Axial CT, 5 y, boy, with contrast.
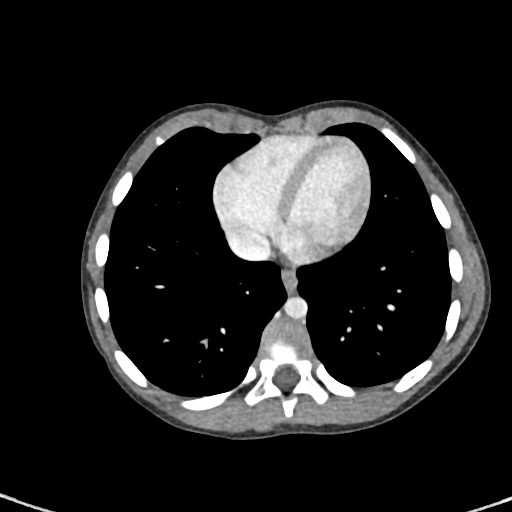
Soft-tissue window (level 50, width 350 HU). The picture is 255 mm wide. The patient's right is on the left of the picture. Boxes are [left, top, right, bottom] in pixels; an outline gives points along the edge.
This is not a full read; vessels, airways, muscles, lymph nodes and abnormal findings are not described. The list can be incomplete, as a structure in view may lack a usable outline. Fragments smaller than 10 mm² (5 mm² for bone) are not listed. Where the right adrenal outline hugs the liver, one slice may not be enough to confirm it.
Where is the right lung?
Outline 188,128 205,128 216,134 254,134 257,137 215,174 211,205 229,250 247,262 274,264 279,269 285,291 285,300 261,330 257,350 243,378 234,387 210,395 174,393 153,383 138,368 116,338 104,284 110,232 118,207 154,152.
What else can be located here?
Spinal canal: [274, 368, 299, 391]
Left lung: outline 342,124 370,126 413,167 443,231 447,251 449,304 439,340 414,367 394,379 373,385 349,385 328,372 314,350 308,330 308,301 298,290 298,271 341,254 358,238 370,209 372,173 367,157 352,138 327,131
Heart: outline 290,134 342,136 358,148 370,178 365,215 348,242 316,261 291,264 277,259 245,259 232,250 222,228 213,202 216,177 226,165 263,139
Esophagus: [281, 270, 296, 292]
Bones: [95, 235, 108, 265]; [95, 288, 108, 321]; [112, 172, 131, 204]; outline 117,351 123,353 142,374 146,384 144,386 136,383 121,368 115,357 115,353; outline 228,392 229,394 221,403 211,408 203,410 194,410 187,408 183,405 184,402 190,400 195,400; [243, 367, 255, 382]; outline 275,344 291,348 297,360 306,360 311,364 309,371 311,377 327,395 327,398 322,403 318,403 309,393 294,391 301,376 297,367 291,362 280,363 273,371 271,382 279,390 280,393 278,395 265,397 251,405 246,401 245,399 247,395 262,377 260,362 264,359 273,359 271,348; [283, 398, 296, 416]; outline 321,364 325,371 332,378 350,388 353,394 351,396 343,396 332,392 320,379 316,372; outline 384,129 388,129 391,131 407,145 414,156 413,162 410,161 386,136 383,132; outline 426,361 431,362 430,368 419,380 407,389 402,391 397,391 395,389 397,384 407,373; [431, 195, 450, 227]; [446, 300, 460, 338]; [449, 250, 462, 281]
Skin surface: outline 329,100 360,102 384,112 404,127 444,172 467,211 487,262 490,304 483,329 467,357 435,390 397,417 373,427 347,433 292,434 246,440 221,438 175,427 145,409 119,385 90,335 82,303 81,261 84,238 97,202 116,166 136,138 153,122 174,110 215,103 273,114